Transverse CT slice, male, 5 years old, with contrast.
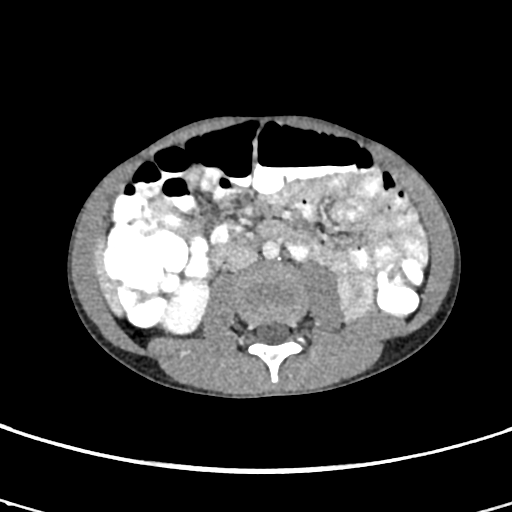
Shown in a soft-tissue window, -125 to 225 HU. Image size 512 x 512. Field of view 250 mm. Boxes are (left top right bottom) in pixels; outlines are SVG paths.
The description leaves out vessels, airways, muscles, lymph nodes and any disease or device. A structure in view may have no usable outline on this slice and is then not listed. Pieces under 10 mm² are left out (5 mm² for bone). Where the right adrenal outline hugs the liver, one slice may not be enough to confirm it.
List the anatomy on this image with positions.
Liver: outline M102 231L103 268L105 274L113 285L123 309L122 317H118L106 301L101 291L96 274L93 257V245Z; about 2.2 cm² on this slice
Duodenum: (211 241 233 267)
Small intestine: outline M376 159L394 174L412 200L429 249L425 265L413 255H407L386 263L376 271L375 309L371 314L354 321H344L333 270L316 259L295 262L283 241L276 237L265 240L257 249L231 239L214 245L209 250V259L217 272L215 276L210 280L184 276L190 257L192 223L198 207L205 218L208 234L224 220L253 227L262 219H270L293 224L332 248H345L359 240L355 225L337 223L329 218L330 198L321 201L316 218L310 222L291 209H275L258 199L236 196L215 202L211 193L201 190L198 184L206 168L218 170L238 187L270 195L294 180L318 179L342 172H372Z; about 39.8 cm² on this slice
Large intestine: outline M257 119L278 120L354 138L371 152L374 168L371 171H338L315 178H296L273 193H261L235 184L217 168L206 167L199 175L194 190L196 210L190 226L188 257L181 280L162 310L159 321L144 328L129 322L116 287L106 272L104 260V245L112 224V205L119 190L136 166L152 151L203 131Z; (376 257 424 317); about 56.6 cm² on this slice
Right kidney: (161 279 208 333); about 4.6 cm² on this slice
Skeleton: outline M290 341L298 344L301 347V349L297 353L286 356L280 362L277 369V381L273 382L271 380L270 368L268 365L258 355L250 353L248 351V348L256 343L273 346Z
Outer skin contour: outline M226 116H302L339 126L392 150L431 185L455 229L461 267L451 310L439 330L420 349L388 369L335 389L303 395L239 399L188 393L151 381L115 359L88 332L72 301L66 268L72 229L88 195L113 168L173 132L196 122Z